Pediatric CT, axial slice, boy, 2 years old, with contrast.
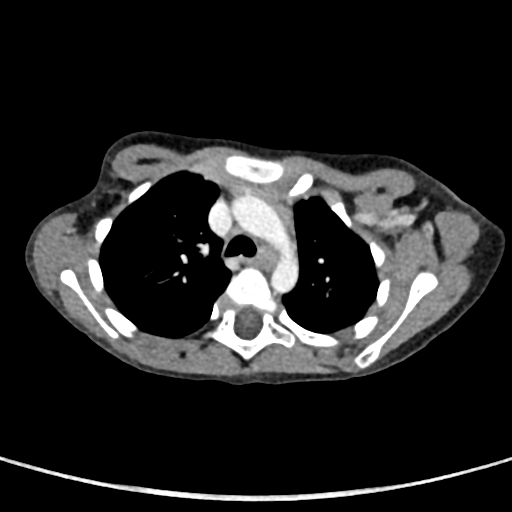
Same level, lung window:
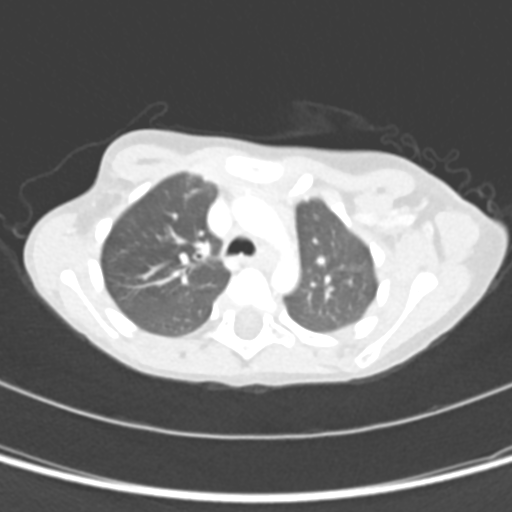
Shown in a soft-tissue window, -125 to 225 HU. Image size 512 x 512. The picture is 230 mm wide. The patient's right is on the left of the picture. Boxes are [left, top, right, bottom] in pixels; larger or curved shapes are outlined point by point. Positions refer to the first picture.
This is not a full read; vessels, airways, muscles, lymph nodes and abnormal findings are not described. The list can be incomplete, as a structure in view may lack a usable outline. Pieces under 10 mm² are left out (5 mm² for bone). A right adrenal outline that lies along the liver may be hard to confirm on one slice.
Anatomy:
The right lung is at outline 178,172 198,175 216,186 218,192 207,212 207,225 220,241 220,257 231,275 201,326 182,336 167,337 139,328 118,308 104,284 100,253 120,214 158,182 with a hole 198,242 210,245 210,254 205,258 197,251 195,245; [226, 237, 241, 255]. Thymus at outline 246,184 261,186 280,194 287,200 292,212 292,221 294,229 293,233 288,228 278,212 266,201 256,195 246,192 235,196 232,195 228,189 233,186. Spinal canal: outline 245,307 249,307 257,311 261,315 262,319 262,325 259,333 251,339 244,339 240,337 234,328 234,319 236,314. Esophagus: [246, 245, 275, 272]. Left lung at outline 313,198 321,200 366,245 377,280 375,296 362,315 332,331 313,331 302,326 290,316 284,303 284,297 295,289 300,280 296,206. The skeleton is at outline 66,270 69,270 74,274 80,291 102,321 109,326 112,325 107,314 107,311 111,309 119,313 133,325 132,331 127,335 118,333 115,336 112,336 108,333 99,320 88,311 83,300 79,296 79,293 62,280 61,275; [88, 260, 101, 289]; [96, 219, 110, 240]; [130, 184, 147, 199]; outline 246,269 258,272 266,284 274,305 268,313 276,325 282,324 280,316 285,313 303,329 328,336 334,342 331,345 313,345 293,334 292,342 289,345 281,342 268,343 251,356 246,357 219,341 214,334 228,311 233,313 234,333 243,340 251,340 256,337 264,325 264,317 267,313 264,309 251,303 239,303 227,292 231,282; outline 235,156 277,164 281,168 281,173 276,178 265,175 241,176 233,174 227,169 226,165 227,161; [292, 175, 311, 194]; [333, 203, 349, 222]; [356, 317, 376, 337]; outline 421,274 431,274 436,280 435,286 422,296 408,312 408,314 399,323 399,325 394,329 392,334 382,344 377,356 365,365 358,364 358,357 370,345 393,329 394,326 401,319 406,308 412,284 415,279; [371, 244, 383, 264]; [378, 281, 388, 303]. Outer skin contour: outline 143,131 229,139 277,148 394,156 433,176 493,221 505,236 505,250 482,294 453,325 414,354 380,371 343,380 284,384 190,380 143,371 113,356 68,322 41,294 26,262 28,241 37,225 92,185 107,152 117,141.